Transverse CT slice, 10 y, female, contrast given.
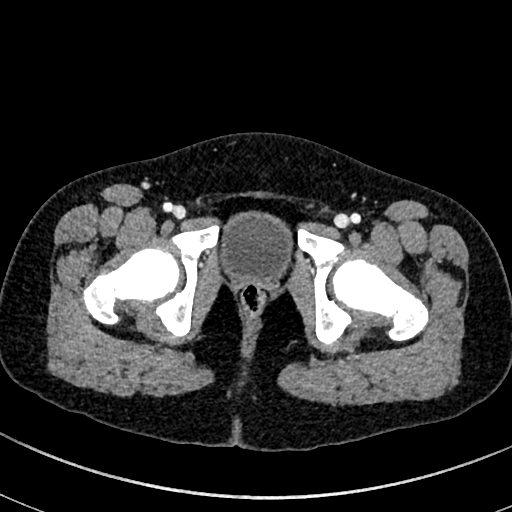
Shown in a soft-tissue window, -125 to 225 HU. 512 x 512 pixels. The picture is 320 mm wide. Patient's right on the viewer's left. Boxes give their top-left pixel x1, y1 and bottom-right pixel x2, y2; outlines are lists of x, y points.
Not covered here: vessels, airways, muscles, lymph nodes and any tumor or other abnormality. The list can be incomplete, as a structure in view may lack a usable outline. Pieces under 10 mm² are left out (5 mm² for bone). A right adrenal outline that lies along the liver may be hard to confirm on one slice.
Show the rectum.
Outline [248, 284, 253, 284, 261, 287, 265, 291, 267, 296, 253, 320, 249, 335, 246, 332, 244, 314, 240, 300, 240, 293].
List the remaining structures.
- Urinary bladder: outline [244, 211, 268, 212, 280, 218, 289, 228, 292, 237, 289, 261, 285, 273, 278, 279, 247, 279, 224, 272, 220, 257, 224, 226, 230, 216]
- Right proximal femur: outline [145, 248, 155, 248, 169, 252, 173, 256, 179, 269, 174, 289, 154, 298, 120, 299, 115, 296, 112, 311, 118, 317, 117, 321, 110, 324, 97, 320, 85, 303, 84, 290, 98, 276, 110, 273, 136, 252]
- Left proximal femur: outline [356, 259, 362, 259, 378, 267, 397, 285, 422, 302, 427, 310, 427, 320, 414, 336, 406, 340, 392, 340, 388, 335, 389, 330, 394, 326, 391, 317, 370, 310, 348, 307, 337, 298, 333, 287, 334, 273, 345, 262]
- Other bones: outline [213, 225, 218, 227, 215, 245, 203, 249, 195, 260, 197, 279, 191, 308, 190, 328, 184, 335, 176, 336, 165, 326, 156, 313, 158, 306, 172, 299, 183, 290, 187, 280, 181, 250, 172, 239, 183, 232, 201, 230]; outline [300, 229, 333, 240, 343, 247, 336, 255, 337, 259, 330, 261, 331, 268, 325, 279, 325, 294, 330, 301, 333, 301, 350, 317, 351, 321, 331, 343, 324, 343, 316, 335, 314, 279, 318, 266, 313, 257, 298, 245, 298, 231]
- Skin surface: outline [242, 132, 272, 132, 317, 142, 435, 190, 456, 201, 477, 220, 495, 246, 510, 279, 511, 289, 510, 374, 487, 398, 446, 421, 354, 443, 309, 451, 270, 453, 236, 447, 175, 444, 114, 429, 52, 405, 23, 388, 1, 369, 1, 277, 26, 226, 55, 192, 104, 168, 153, 158, 203, 140]